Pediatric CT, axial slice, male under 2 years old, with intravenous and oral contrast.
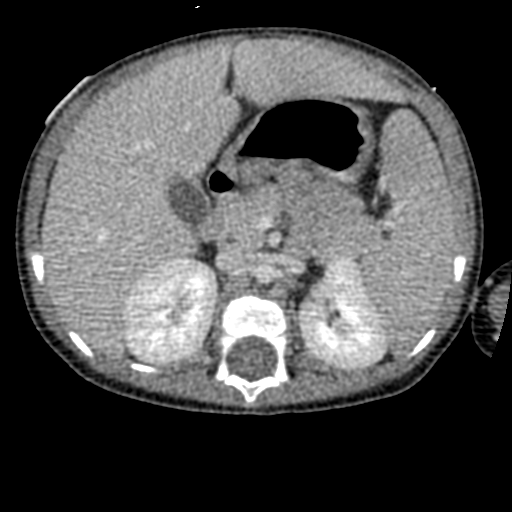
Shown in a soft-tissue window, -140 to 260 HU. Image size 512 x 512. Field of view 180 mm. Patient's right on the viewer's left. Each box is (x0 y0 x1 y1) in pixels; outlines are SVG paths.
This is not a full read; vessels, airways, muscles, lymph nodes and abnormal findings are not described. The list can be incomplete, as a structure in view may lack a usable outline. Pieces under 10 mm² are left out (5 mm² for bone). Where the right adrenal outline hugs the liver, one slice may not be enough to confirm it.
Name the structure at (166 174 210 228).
Gallbladder.
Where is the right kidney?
Outline M177 257H190L208 264L217 279L214 310L204 343L194 355L176 363L158 365L140 361L130 353L124 338L122 309L126 294L147 268Z.
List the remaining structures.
- Spinal canal: (227 336 277 380)
- Liver: outline M248 39L292 41L332 50L384 74L411 101L399 103L344 94L292 93L257 105L235 92L234 66L230 58L222 86L239 108L236 126L199 179L174 171L163 186V199L169 215L190 231L197 249L149 265L131 281L120 312L126 356L113 358L103 355L60 318L47 291L41 237L48 192L64 143L85 110L122 81L184 54Z
- Spleen: outline M401 107L410 108L417 115L437 147L451 189L458 222V241L451 280L437 316L424 335L397 357L391 352L388 329L366 291L361 262L386 242L392 230L394 212L382 170L381 136L388 116Z
- Stomach: outline M293 96L347 99L367 113L373 124L375 145L362 177L345 184L299 163L268 174L244 177L220 163L222 152L249 120L274 100Z
- Pancreas: outline M268 181H274L280 185L284 194V203L280 212L263 219V245L261 248L254 252L219 248L217 246L218 239L228 229L225 214L229 203L236 200L247 190L256 188Z; (312 197 378 253)
- Duodenum: outline M218 164L231 174L240 178L245 185V189L237 197L229 200L226 203L223 213V221L226 226L214 240H209L208 235L215 214L216 202L206 186L205 179L207 174Z
- Small intestine: outline M293 166L306 168L320 177L354 188L363 198L365 212L324 194L315 196L311 201L314 232L326 242L346 247L358 256L357 259L343 254L326 263H314L285 252L284 239L290 222L285 211L286 189L274 175Z
- Left kidney: outline M337 257L352 259L357 264L364 293L387 335L385 354L369 367H331L312 355L302 341L298 326L300 303L309 295L320 306L325 304L316 285L325 266Z
- Bones: (31 254 43 281); (69 332 91 355); outline M243 296H254L274 302L282 311L285 321V329L280 334L285 338L282 358L287 379L276 386L266 387L249 402L238 388L216 377L222 361L229 375H235L251 383L275 374L278 353L271 342L255 334L237 338L226 352H223L224 346L221 342L227 334L222 325L223 315L231 301Z; (411 330 434 354); (454 256 465 281)
- Skin surface: outline M250 26L319 29L371 44L410 66L449 106L469 146L481 194L486 250L482 255L479 281L483 282L501 265L510 266L507 301L510 310L493 337L495 343L489 356L476 344L468 318L451 346L435 364L417 382L399 393L324 411L235 415L185 411L118 395L83 378L44 340L30 317L19 282L15 217L22 177L49 114L81 80L129 54L197 32Z